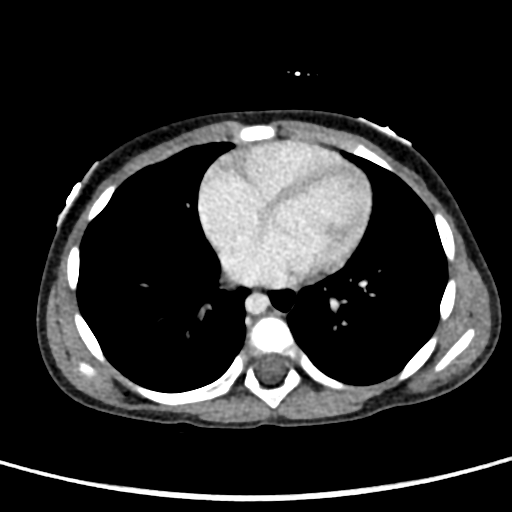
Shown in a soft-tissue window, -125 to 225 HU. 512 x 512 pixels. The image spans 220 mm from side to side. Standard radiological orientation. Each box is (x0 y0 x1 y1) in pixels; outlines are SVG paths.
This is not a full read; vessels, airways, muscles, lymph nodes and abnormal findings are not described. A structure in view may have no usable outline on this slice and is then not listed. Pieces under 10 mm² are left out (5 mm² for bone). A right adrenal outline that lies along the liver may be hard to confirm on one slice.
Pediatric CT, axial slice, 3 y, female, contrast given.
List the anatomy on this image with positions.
Right lung: outline M221 142L230 147L205 169L197 187L195 208L203 236L219 264L217 279L211 285L230 293L246 290L243 342L231 363L213 381L185 391L151 389L132 380L110 361L84 318L78 302L80 247L90 223L129 178L189 148Z with a hole M205 301H209L214 309L208 311L200 323L195 314Z. Heart at outline M274 140L305 142L337 154L361 170L370 189L367 221L350 255L328 275L302 285L263 286L236 277L210 243L199 214L200 187L216 160L236 148Z. The vertebral canal is at (257 356 283 382). Esophagus: (266 288 296 314). Left lung: outline M351 157L362 158L390 172L418 197L433 219L447 268L439 315L430 336L396 373L374 383L341 381L316 366L298 344L288 324V315L296 302L283 311L270 298L272 292L288 290L297 299L302 289L315 286L338 273L363 248L376 213V192L369 175Z with a hole M364 276L370 280L369 290L378 294L376 298H370L355 285Z with a hole M329 295L346 297L350 301L340 308L337 316L329 310Z with a hole M342 318L350 325L333 332L331 325Z. Bone: (67 248 79 288); (75 315 103 359); (89 187 113 218); outline M238 356L242 360V368L240 372L225 392L209 399L182 404H166L151 399L138 390V388H142L153 392L178 394L202 388L218 380L230 368Z; (240 126 273 140); outline M250 369L253 372L259 387L263 390H273L280 388L285 383L286 378L291 370H293L298 375L299 380L279 401L278 404L275 407H272L245 384L247 373Z; (252 318 292 352); outline M303 355L318 371L328 378L339 383L341 387H333L315 379L302 365L301 361Z; outline M360 145L382 159L390 168L384 167L370 159L356 154L354 150Z; (401 339 435 378); (436 215 454 258); outline M469 330H473V336L466 347L444 367L437 370L436 367L441 360L461 337Z; (440 281 455 318). Body surface (skin) at outline M280 108L323 110L362 118L402 138L429 162L463 214L497 289L501 324L497 342L487 361L464 383L438 397L362 419L309 427L208 429L152 423L105 413L73 399L59 387L44 362L37 333V304L55 230L89 172L100 159L120 145L159 126L218 112Z.